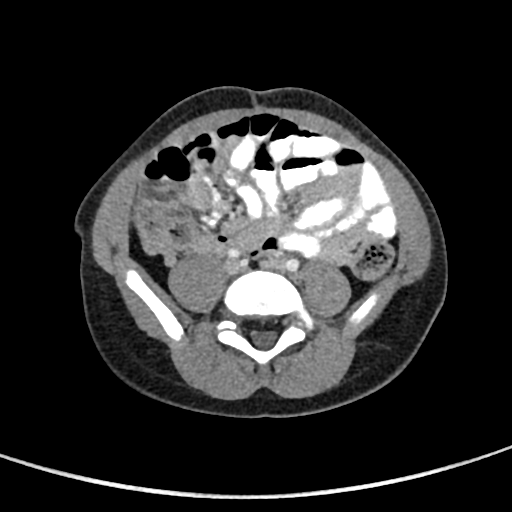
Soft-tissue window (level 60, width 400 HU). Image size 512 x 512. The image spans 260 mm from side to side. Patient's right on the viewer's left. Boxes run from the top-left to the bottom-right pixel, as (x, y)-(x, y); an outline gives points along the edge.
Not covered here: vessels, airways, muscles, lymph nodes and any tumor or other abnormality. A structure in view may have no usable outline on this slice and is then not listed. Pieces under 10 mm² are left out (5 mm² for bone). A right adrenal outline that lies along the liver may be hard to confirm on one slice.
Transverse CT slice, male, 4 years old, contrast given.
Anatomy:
Large intestine: outline (194, 181) (201, 181) (208, 187) (213, 203) (207, 211) (195, 209) (191, 211) (194, 220) (191, 241) (178, 252) (174, 264) (167, 266) (161, 253) (150, 255) (142, 247) (140, 236) (132, 221) (136, 186) (170, 190); (351, 239)-(395, 283). Small intestine: outline (255, 112) (290, 118) (365, 155) (379, 171) (389, 192) (396, 218) (395, 235) (389, 240) (372, 237) (363, 241) (348, 267) (291, 252) (252, 259) (235, 248) (228, 249) (223, 255) (186, 253) (194, 235) (213, 209) (215, 197) (212, 190) (201, 179) (178, 186) (153, 187) (138, 182) (139, 171) (160, 148) (180, 145) (204, 130). The bones are at outline (130, 270) (133, 270) (137, 273) (142, 281) (172, 313) (179, 323) (183, 332) (178, 340) (174, 339) (166, 332) (149, 306) (126, 283) (127, 272); outline (223, 321) (233, 322) (235, 324) (235, 327) (232, 330) (246, 340) (254, 349) (259, 351) (266, 352) (272, 349) (282, 334) (292, 326) (302, 330) (304, 333) (304, 337) (303, 339) (288, 345) (264, 363) (260, 363) (240, 349) (226, 344) (218, 338) (218, 334) (223, 331) (222, 329) (218, 328) (218, 325); outline (254, 271) (268, 272) (285, 279) (300, 297) (302, 306) (311, 319) (311, 326) (309, 327) (306, 324) (296, 310) (283, 314) (263, 315) (258, 313) (237, 314) (232, 311) (225, 302) (227, 291) (234, 280); (351, 295)-(376, 322). Skin surface at outline (219, 86) (252, 89) (297, 87) (327, 96) (355, 115) (402, 160) (435, 209) (447, 256) (443, 304) (409, 365) (390, 383) (366, 397) (327, 411) (295, 417) (241, 418) (199, 413) (159, 403) (130, 389) (108, 369) (94, 346) (82, 305) (80, 250) (75, 228) (78, 208) (102, 173) (161, 114) (188, 96).